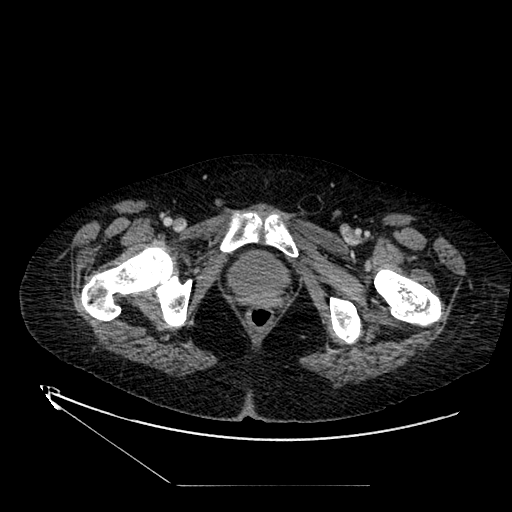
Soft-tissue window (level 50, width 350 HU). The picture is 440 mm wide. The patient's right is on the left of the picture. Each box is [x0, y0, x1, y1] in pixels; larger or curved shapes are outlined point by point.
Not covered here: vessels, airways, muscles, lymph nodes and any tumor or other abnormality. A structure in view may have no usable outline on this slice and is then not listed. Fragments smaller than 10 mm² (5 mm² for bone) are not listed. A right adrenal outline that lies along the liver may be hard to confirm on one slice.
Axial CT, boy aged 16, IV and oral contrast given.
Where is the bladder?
Outline 253,248 267,250 282,262 289,275 289,283 285,289 279,292 238,293 230,287 227,280 229,268 242,254.
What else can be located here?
Upper right femur: outline 152,247 165,252 171,260 171,273 167,280 131,293 114,292 111,296 113,303 120,308 119,313 108,321 93,317 82,303 82,292 86,284 96,274 115,268 140,254 144,249
Rectum: outline 256,306 269,308 273,313 272,320 268,328 260,333 254,332 250,328 246,320 247,310 251,307
Upper left femur: outline 381,270 390,270 400,274 432,292 440,301 441,312 439,318 432,323 422,324 393,316 389,305 374,287 374,278
Remaining bones: outline 172,275 176,275 178,281 182,285 189,279 192,281 187,304 186,319 182,325 178,326 167,326 168,324 163,318 160,303 155,292 156,288 166,282; outline 248,212 256,213 261,219 261,226 258,228 257,231 258,240 244,243 230,252 223,252 220,249 220,246 231,227 233,216 236,213 241,215; outline 273,213 277,214 277,219 283,224 290,235 292,241 295,244 295,247 298,252 296,257 288,255 279,248 266,243 265,235 267,232 264,230 264,222 266,218; outline 331,297 341,300 347,300 351,302 356,308 360,320 360,333 351,343 347,343 338,337 332,328 329,309 329,300
Body surface (skin): outline 255,152 299,154 332,162 370,180 391,184 443,204 483,229 511,259 509,296 487,362 438,389 420,393 374,413 340,421 308,425 268,423 257,419 212,421 160,407 131,395 62,361 36,342 20,311 20,283 35,250 64,219 92,200 127,184 202,160